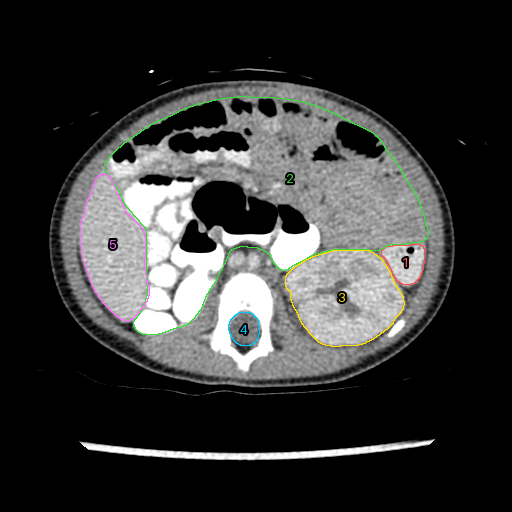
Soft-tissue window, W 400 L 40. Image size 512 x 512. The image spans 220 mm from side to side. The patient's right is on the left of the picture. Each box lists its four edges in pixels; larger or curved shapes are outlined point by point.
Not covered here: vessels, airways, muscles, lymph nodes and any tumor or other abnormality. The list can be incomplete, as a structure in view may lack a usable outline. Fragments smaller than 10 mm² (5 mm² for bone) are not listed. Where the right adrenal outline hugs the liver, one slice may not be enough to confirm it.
Axial CT image, girl under 2 years old, IV and oral contrast given.
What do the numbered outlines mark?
1: large intestine
2: small intestine
3: left kidney
4: spinal canal
5: liver
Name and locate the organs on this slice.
Spinal canal: outline (239, 312) (250, 312) (258, 320) (259, 334) (256, 341) (250, 345) (240, 345) (236, 343) (229, 333) (229, 321) (235, 314). The liver is at outline (103, 173) (111, 178) (125, 210) (145, 233) (144, 266) (149, 295) (130, 320) (120, 319) (98, 297) (82, 258) (80, 223) (95, 178). The small intestine is at outline (238, 96) (299, 100) (373, 132) (417, 196) (428, 235) (423, 241) (391, 244) (379, 250) (324, 251) (285, 270) (276, 267) (261, 249) (234, 248) (201, 309) (188, 324) (158, 334) (142, 334) (135, 329) (133, 321) (147, 294) (146, 230) (122, 201) (104, 171) (104, 164) (118, 147) (150, 124) (195, 104). Large intestine: outline (410, 244) (420, 244) (423, 246) (423, 269) (420, 277) (414, 283) (402, 284) (393, 276) (386, 260) (381, 255) (381, 250) (385, 246). The left kidney is at outline (332, 250) (373, 252) (383, 260) (403, 296) (403, 309) (393, 323) (365, 343) (331, 346) (318, 342) (301, 323) (290, 299) (291, 292) (285, 286) (285, 276) (294, 266). Bones at outline (241, 273) (249, 273) (259, 277) (268, 287) (272, 298) (272, 314) (268, 325) (272, 349) (266, 355) (252, 360) (246, 370) (241, 369) (230, 355) (221, 353) (219, 350) (215, 351) (211, 346) (211, 336) (218, 322) (220, 295) (226, 284) (234, 276) with a hole (241, 309) (253, 312) (262, 327) (262, 336) (258, 345) (244, 356) (230, 345) (228, 331) (230, 319); left=388, top=320, right=404, bottom=336. Skin surface: outline (240, 78) (283, 80) (316, 86) (371, 110) (413, 145) (437, 177) (447, 200) (455, 251) (451, 279) (439, 309) (406, 347) (376, 367) (349, 379) (305, 387) (230, 387) (200, 385) (165, 377) (121, 357) (91, 337) (70, 314) (56, 286) (48, 245) (50, 220) (60, 189) (80, 157) (115, 122) (155, 96) (184, 86).